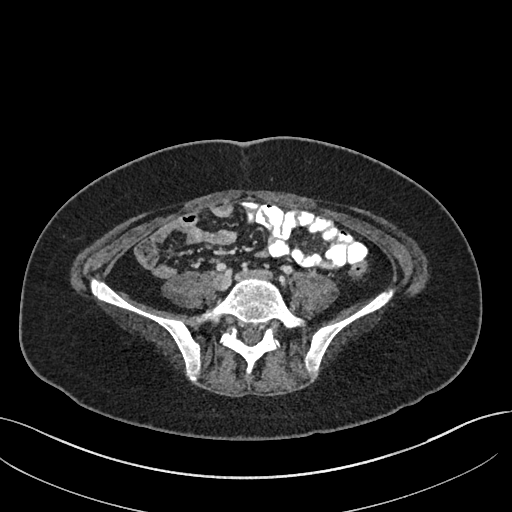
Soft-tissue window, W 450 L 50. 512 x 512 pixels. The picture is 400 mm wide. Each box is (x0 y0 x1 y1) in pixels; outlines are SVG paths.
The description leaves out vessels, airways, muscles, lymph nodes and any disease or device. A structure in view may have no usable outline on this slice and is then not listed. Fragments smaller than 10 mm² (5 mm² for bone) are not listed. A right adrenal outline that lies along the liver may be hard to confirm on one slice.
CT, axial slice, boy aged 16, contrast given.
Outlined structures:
- Small bowel: outline M191 212L197 215L198 218L195 225L199 229L210 233H214L220 229L232 230L237 234L234 242L230 244H215L205 240L186 245L187 235L182 231L174 229L161 243L156 242L155 246L159 255L157 263L174 267L177 270L176 274L163 279L144 268L134 256V247L162 226Z; outline M222 202H229L233 207L231 213L227 216H218L214 214L209 207L214 204Z; outline M242 201L273 203L285 211L303 210L329 218L338 228L348 231L355 240L361 242L367 248V254L359 261L329 270L301 266L288 254L255 257L254 254L267 243L268 230L259 222H247L246 210L238 203Z
- Large bowel: outline M362 261H364L367 264L365 272L359 277L350 276L348 272L351 267L354 264Z
- Bone: outline M93 280L103 283L123 300L139 310L161 318L182 322L191 338L199 347V368L195 375V379H191L188 375L186 362L182 352L173 336L164 326L150 317L136 311L100 299L92 291L91 285Z; outline M250 279L265 281L274 286L287 309L301 321L299 324L288 327L276 317L253 323L244 321L231 313H222L214 321L200 320L203 315L211 313L237 284L243 280Z; outline M233 328L236 331L235 338L249 347L254 346L260 342L263 339L266 331L268 329H271L272 337L275 341H277L278 345L277 344L274 349L265 351L253 363L251 370L248 372V363L246 359L241 354L225 345L220 340L225 333L231 334Z; outline M390 292L391 295L381 306L347 323L333 336L321 356V359L316 369L307 367L306 356L310 350L312 338L316 332L323 327L340 322L350 317L381 294H388Z
- Body surface (skin): outline M274 136L309 138L364 154L410 178L441 203L471 249L481 285L479 334L463 368L438 391L384 419L334 433H316L279 441L194 439L127 425L85 409L41 379L22 352L18 320L28 261L52 217L77 192L97 178L157 150L199 140L246 142Z